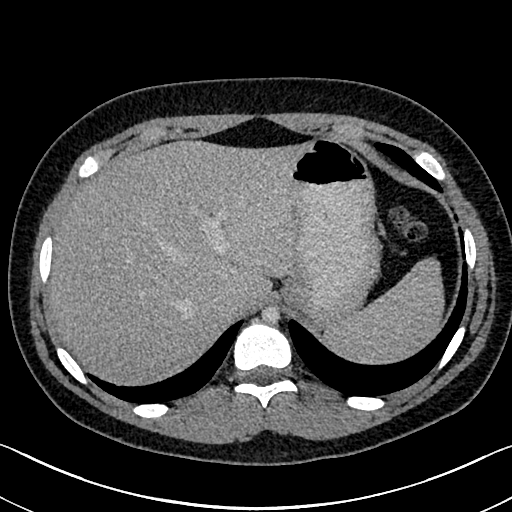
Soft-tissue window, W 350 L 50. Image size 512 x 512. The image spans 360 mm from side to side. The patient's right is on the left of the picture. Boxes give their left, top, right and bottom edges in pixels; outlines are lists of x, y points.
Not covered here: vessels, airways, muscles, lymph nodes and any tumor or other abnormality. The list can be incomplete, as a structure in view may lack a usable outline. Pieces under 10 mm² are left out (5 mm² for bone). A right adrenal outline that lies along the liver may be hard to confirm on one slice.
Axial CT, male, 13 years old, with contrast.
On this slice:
| Structure | Location |
|---|---|
| Liver | outline (181, 140) (238, 149) (274, 148) (311, 141) (291, 169) (295, 223) (293, 261) (286, 275) (275, 274) (271, 278) (271, 294) (262, 307) (230, 323) (184, 369) (147, 384) (116, 383) (88, 371) (68, 350) (57, 331) (50, 297) (56, 231) (73, 195) (94, 174) (130, 155) |
| Right lung | outline (236, 324) (238, 325) (237, 331) (219, 366) (192, 393) (162, 401) (128, 401) (108, 392) (97, 383) (97, 381) (101, 381) (116, 387) (140, 388) (163, 382) (181, 374) (196, 363) (231, 326) |
| Spinal canal | left=252, top=365, right=274, bottom=385 |
| Stomach | outline (316, 137) (338, 142) (366, 164) (375, 191) (374, 226) (382, 252) (379, 274) (367, 291) (363, 306) (323, 330) (287, 306) (280, 297) (280, 290) (292, 271) (297, 248) (294, 164) |
| Left lung | outline (463, 285) (466, 289) (463, 314) (443, 352) (426, 373) (394, 391) (376, 395) (345, 393) (323, 381) (306, 364) (292, 340) (289, 325) (291, 321) (306, 330) (328, 352) (346, 362) (360, 366) (398, 364) (419, 354) (438, 337) (458, 305); outline (384, 144) (388, 146) (394, 146) (402, 150) (438, 184) (438, 188) (434, 188) (419, 177) (413, 175) (405, 167) (397, 163) (387, 153) (378, 148) (378, 145) |
| Spleen | outline (431, 255) (437, 258) (440, 266) (443, 314) (437, 331) (423, 347) (404, 359) (379, 364) (351, 361) (330, 348) (323, 336) (327, 329) (384, 294) (416, 263) |
| Large intestine | left=387, top=203, right=430, bottom=243; left=388, top=240, right=408, bottom=257 |
| Bones | left=39, top=238, right=51, bottom=280; outline (58, 349) (64, 350) (77, 364) (85, 379) (85, 382) (80, 381) (68, 371) (60, 360) (58, 355); left=80, top=157, right=97, bottom=176; left=134, top=404, right=167, bottom=417; left=234, top=324, right=290, bottom=369; outline (285, 380) (290, 381) (295, 386) (296, 389) (278, 391) (269, 398) (265, 406) (262, 405) (258, 397) (251, 393) (238, 392) (235, 389) (236, 386) (244, 383) (253, 384) (259, 387) (265, 387); left=348, top=397, right=383, bottom=410; outline (424, 152) (430, 155) (438, 163) (444, 174) (442, 178) (440, 179) (431, 174) (416, 160) (416, 158); outline (460, 328) (463, 328) (464, 331) (461, 341) (450, 358) (443, 365) (440, 366) (442, 358) (450, 342); left=464, top=230, right=475, bottom=266 |
| Skin surface | outline (284, 76) (350, 80) (401, 94) (438, 116) (475, 155) (497, 194) (511, 230) (511, 329) (491, 374) (464, 407) (422, 429) (354, 455) (290, 465) (232, 465) (163, 455) (123, 445) (81, 426) (50, 400) (32, 375) (18, 346) (10, 316) (8, 260) (12, 230) (20, 201) (36, 166) (67, 128) (100, 104) (127, 92) (175, 82) |